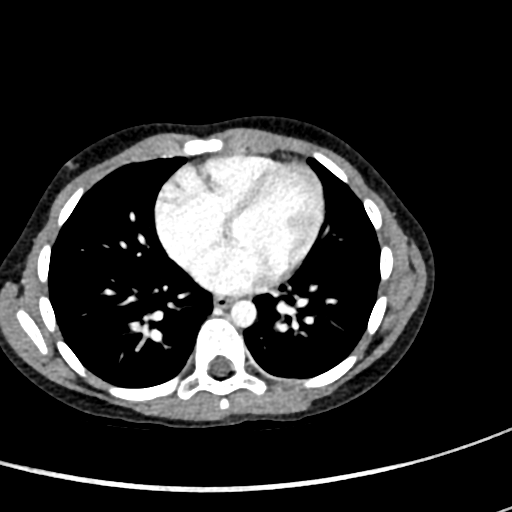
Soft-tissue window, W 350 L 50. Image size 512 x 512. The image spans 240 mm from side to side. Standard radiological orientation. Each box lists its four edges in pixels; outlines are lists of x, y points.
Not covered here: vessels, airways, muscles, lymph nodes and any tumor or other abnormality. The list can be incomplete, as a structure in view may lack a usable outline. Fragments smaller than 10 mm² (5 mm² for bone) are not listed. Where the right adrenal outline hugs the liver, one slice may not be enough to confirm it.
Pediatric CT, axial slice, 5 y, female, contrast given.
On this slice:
The vertebral canal is at left=210, top=356, right=229, bottom=376. Right lung at outline (173, 158) (181, 158) (183, 162) (157, 190) (151, 208) (151, 224) (147, 228) (153, 228) (165, 255) (209, 295) (211, 309) (201, 317) (193, 346) (172, 377) (143, 387) (119, 385) (87, 367) (66, 341) (50, 298) (52, 250) (78, 203) (99, 182) (132, 164) with a hole (131, 209) (136, 213) (135, 224) (127, 219) with a hole (136, 231) (141, 231) (146, 237) (150, 244) (148, 250) (138, 244) with a hole (118, 239) (124, 239) (130, 248) (122, 250) (117, 245) with a hole (160, 276) (170, 289) (167, 294) (161, 292) (150, 300) (149, 292) (161, 284) with a hole (186, 284) (194, 288) (196, 305) (181, 312) (168, 310) (165, 302) (173, 299) with a hole (131, 285) (141, 292) (142, 300) (123, 308) (113, 308) (113, 303) (130, 292) with a hole (105, 287) (117, 289) (120, 295) (110, 298) (99, 296) (97, 293) with a hole (156, 307) (166, 312) (164, 319) (156, 325) (164, 332) (164, 340) (175, 345) (165, 352) (159, 345) (148, 341) (141, 352) (147, 359) (144, 361) (133, 353) (139, 336) (119, 336) (126, 330) (120, 322) (137, 319). Left lung at outline (313, 161) (341, 181) (363, 207) (379, 249) (379, 280) (365, 327) (342, 359) (328, 369) (306, 377) (276, 375) (256, 360) (244, 337) (245, 332) (260, 321) (255, 302) (258, 297) (267, 295) (271, 298) (276, 316) (265, 320) (276, 336) (290, 332) (291, 338) (310, 339) (311, 334) (303, 328) (313, 326) (319, 318) (345, 331) (332, 318) (334, 311) (306, 311) (312, 295) (320, 289) (317, 282) (310, 281) (304, 293) (296, 291) (291, 283) (311, 264) (328, 236) (339, 242) (348, 239) (346, 235) (339, 236) (330, 222) (328, 196) (320, 176) (311, 165) with a hole (327, 295) (341, 300) (338, 310) (323, 305) (322, 299). The heart is at outline (224, 155) (255, 155) (278, 164) (304, 164) (313, 171) (321, 186) (323, 216) (315, 237) (296, 269) (284, 281) (265, 291) (234, 295) (205, 288) (171, 257) (158, 235) (155, 205) (166, 182) (186, 164) (197, 165). Esophagus at left=213, top=296, right=231, bottom=309. Right nipple area at left=65, top=161, right=78, bottom=169. Bone: outline (20, 310) (22, 310) (28, 315) (39, 330) (47, 349) (45, 353) (42, 353) (40, 351) (20, 324) (17, 317) (17, 314); left=37, top=246, right=49, bottom=281; left=39, top=297, right=54, bottom=330; left=57, top=342, right=84, bottom=375; left=58, top=188, right=82, bottom=224; outline (176, 378) (177, 382) (174, 389) (171, 392) (148, 400) (128, 400) (118, 397) (110, 391) (112, 388) (149, 388) (164, 384); outline (212, 319) (226, 320) (234, 328) (244, 348) (243, 370) (264, 384) (265, 389) (262, 393) (258, 394) (246, 387) (239, 387) (225, 394) (215, 394) (205, 389) (199, 389) (187, 399) (178, 395) (181, 383) (196, 369) (198, 335) (204, 324) with a hole (217, 354) (229, 358) (237, 372) (231, 378) (221, 382) (212, 379) (206, 373) (208, 362); left=184, top=139, right=221, bottom=154; outline (352, 356) (355, 357) (354, 362) (337, 379) (325, 385) (316, 387) (308, 387) (305, 384) (307, 381) (327, 372); outline (316, 153) (321, 154) (333, 162) (345, 174) (346, 181) (341, 179) (320, 162) (314, 155); left=364, top=199, right=381, bottom=228; left=368, top=297, right=386, bottom=333; left=380, top=247, right=392, bottom=279. The body surface (skin) is at outline (258, 115) (307, 122) (344, 141) (386, 181) (427, 238) (434, 263) (431, 300) (411, 345) (381, 380) (342, 405) (302, 419) (178, 431) (78, 411) (42, 390) (1, 355) (1, 256) (16, 241) (44, 191) (66, 162) (94, 142) (132, 126) (148, 123) (199, 124).